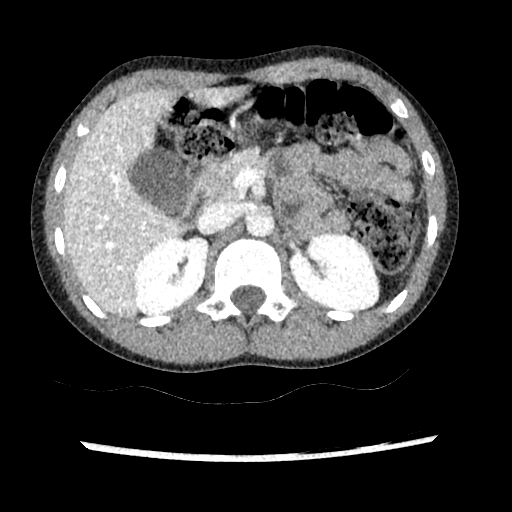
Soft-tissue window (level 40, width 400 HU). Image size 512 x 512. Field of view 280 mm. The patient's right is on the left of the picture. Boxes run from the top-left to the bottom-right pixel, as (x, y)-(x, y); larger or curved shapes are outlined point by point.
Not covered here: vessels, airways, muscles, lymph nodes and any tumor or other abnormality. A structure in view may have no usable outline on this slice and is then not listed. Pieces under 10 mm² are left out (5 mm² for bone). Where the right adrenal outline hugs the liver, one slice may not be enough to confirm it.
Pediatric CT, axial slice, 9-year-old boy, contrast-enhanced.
On this slice:
- Spinal canal: (231, 284)-(265, 311)
- Liver: outline (164, 88) (182, 91) (157, 120) (151, 146) (139, 152) (129, 164) (125, 181) (131, 191) (152, 208) (176, 218) (175, 226) (179, 233) (157, 240) (137, 260) (131, 280) (137, 315) (129, 319) (104, 310) (74, 270) (65, 236) (65, 190) (78, 148) (103, 112) (114, 101) (129, 94); (192, 83)-(255, 105)
- Gallbladder: outline (150, 149) (163, 150) (173, 155) (183, 166) (191, 182) (191, 194) (183, 211) (178, 216) (168, 215) (158, 210) (128, 183) (127, 178) (131, 165) (143, 152)
- Pancreas: outline (247, 150) (256, 150) (258, 153) (258, 159) (254, 166) (238, 172) (233, 177) (231, 184) (238, 196) (237, 199) (232, 201) (212, 201) (208, 194) (208, 183) (215, 169) (234, 155)
- Duodenum: outline (199, 180) (205, 180) (207, 182) (206, 192) (208, 204) (195, 226) (192, 229) (181, 232) (178, 229) (178, 220) (186, 209) (194, 191) (196, 183)
- Small intestine: outline (374, 136) (387, 138) (403, 148) (411, 158) (413, 167) (408, 178) (414, 185) (413, 200) (339, 185) (319, 175) (316, 179) (331, 192) (345, 213) (349, 231) (322, 231) (311, 235) (305, 242) (300, 241) (277, 215) (272, 189) (262, 165) (263, 154) (282, 144) (310, 140) (329, 156) (343, 146)
- Large intestine: outline (318, 77) (350, 81) (370, 90) (403, 127) (407, 141) (400, 145) (385, 135) (375, 134) (329, 148) (308, 137) (295, 137) (276, 145) (242, 148) (221, 160) (207, 178) (192, 181) (181, 157) (157, 129) (164, 112) (181, 94) (187, 94) (200, 106) (222, 108) (233, 130) (240, 114) (252, 103) (254, 92) (261, 83) (298, 84); outline (342, 187) (391, 196) (410, 203) (419, 212) (422, 218) (421, 232) (407, 265) (399, 273) (385, 275) (380, 272) (366, 245) (351, 233) (350, 223) (337, 194)
- Right kidney: outline (173, 236) (180, 236) (184, 240) (198, 236) (206, 240) (208, 249) (203, 280) (190, 297) (173, 309) (148, 316) (136, 304) (133, 285) (136, 268) (156, 244)
- Left kidney: outline (323, 233) (345, 234) (366, 249) (379, 281) (379, 294) (374, 304) (353, 311) (331, 309) (310, 300) (301, 291) (290, 269) (290, 257) (298, 249) (322, 278) (323, 274) (318, 264) (308, 255) (307, 247) (313, 236)
- Skeleton: (54, 166)-(66, 191); (54, 228)-(64, 254); (77, 124)-(88, 135); (83, 295)-(104, 317); (140, 315)-(169, 327); outline (242, 239) (267, 244) (279, 259) (282, 291) (294, 305) (278, 321) (258, 312) (266, 294) (261, 287) (253, 284) (239, 285) (231, 292) (230, 300) (240, 312) (237, 315) (230, 314) (225, 318) (213, 319) (209, 314) (197, 309) (198, 305) (214, 292) (214, 272) (220, 254) (230, 244); (327, 310)-(352, 320); (386, 290)-(406, 312); (391, 99)-(407, 117); (422, 151)-(434, 174); (427, 216)-(437, 245)
- Outer skin contour: outline (307, 45) (343, 48) (378, 65) (422, 106) (447, 146) (457, 180) (457, 233) (449, 265) (429, 303) (409, 325) (385, 343) (343, 363) (315, 369) (240, 365) (197, 372) (165, 371) (128, 361) (92, 342) (53, 302) (38, 271) (32, 246) (30, 212) (34, 183) (42, 158) (61, 125) (103, 76) (131, 60) (156, 55) (245, 58)